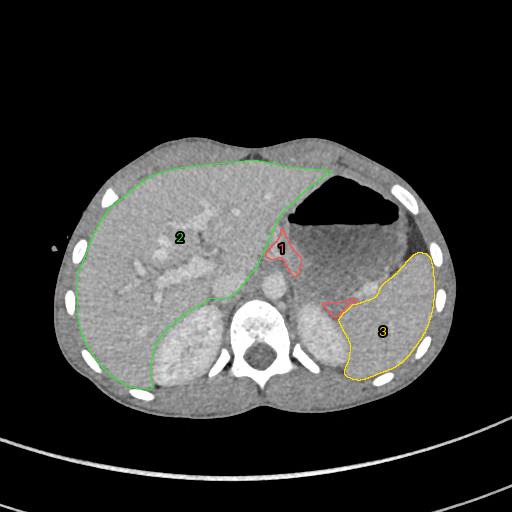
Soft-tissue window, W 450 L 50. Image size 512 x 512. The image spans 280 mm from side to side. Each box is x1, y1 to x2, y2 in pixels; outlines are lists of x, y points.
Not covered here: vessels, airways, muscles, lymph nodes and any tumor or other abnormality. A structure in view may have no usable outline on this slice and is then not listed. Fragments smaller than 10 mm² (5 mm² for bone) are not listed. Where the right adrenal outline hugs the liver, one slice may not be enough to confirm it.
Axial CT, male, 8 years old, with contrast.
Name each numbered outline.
1: pancreas
2: liver
3: spleen
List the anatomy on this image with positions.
Spinal canal: outline [259, 343, 269, 345, 273, 348, 275, 352, 275, 356, 272, 362, 265, 368, 253, 367, 249, 364, 246, 359, 247, 350, 252, 345]
Liver: outline [245, 160, 331, 172, 310, 186, 281, 214, 256, 268, 234, 294, 226, 298, 209, 298, 164, 332, 151, 358, 151, 389, 120, 382, 97, 362, 88, 349, 77, 315, 77, 275, 100, 220, 113, 204, 154, 174, 185, 166]; 90.2 cm²
Spleen: outline [417, 252, 430, 257, 434, 276, 433, 307, 425, 332, 410, 354, 395, 367, 365, 379, 347, 377, 344, 369, 350, 344, 339, 317, 352, 304, 373, 298, 380, 286]; 22.4 cm²
Stomach: outline [335, 173, 362, 180, 396, 201, 404, 214, 407, 245, 400, 263, 386, 279, 365, 283, 344, 299, 323, 301, 310, 296, 301, 287, 304, 260, 288, 237, 283, 217, 310, 189]; 34.2 cm²
Pancreas: outline [281, 228, 283, 229, 290, 245, 301, 257, 299, 273, 296, 276, 293, 276, 290, 273, 284, 261, 280, 257, 270, 259, 265, 255, 266, 251, 279, 237]; outline [351, 298, 357, 298, 357, 300, 350, 303, 339, 315, 335, 317, 332, 316, 322, 305, 323, 302, 340, 302]; 3.4 cm²
Left adrenal gland: x1=293 y1=284 x2=299 y2=316
Right kidney: outline [206, 304, 217, 306, 223, 317, 221, 343, 212, 365, 202, 376, 193, 381, 169, 386, 157, 384, 152, 374, 154, 357, 160, 342, 180, 320]; 12.2 cm²
Left kidney: outline [308, 301, 314, 301, 319, 304, 334, 320, 345, 337, 348, 344, 348, 354, 342, 366, 331, 367, 318, 362, 300, 340, 295, 320, 302, 304]; 7.1 cm²
Bones: x1=66 y1=291 x2=75 y2=313; x1=72 y1=240 x2=86 y2=262; x1=82 y1=351 x2=99 y2=371; x1=102 y1=189 x2=116 y2=206; x1=131 y1=390 x2=152 y2=399; x1=210 y1=350 x2=230 y2=375; outline [252, 300, 260, 300, 277, 310, 283, 319, 290, 346, 288, 357, 291, 368, 284, 373, 270, 376, 263, 384, 247, 376, 237, 376, 232, 371, 233, 351, 230, 340, 232, 320, 236, 312] with a hole [260, 341, 269, 344, 277, 354, 271, 365, 264, 370, 252, 368, 243, 358, 245, 350, 253, 343]; x1=293 y1=345 x2=318 y2=372; x1=374 y1=373 x2=392 y2=385; outline [397, 185, 410, 193, 415, 199, 417, 204, 417, 210, 415, 212, 412, 212, 408, 209, 394, 195, 392, 189]; x1=416 y1=337 x2=429 y2=357; x1=430 y1=244 x2=441 y2=265; x1=436 y1=290 x2=445 y2=310
Skin surface: outline [180, 138, 208, 138, 240, 147, 265, 147, 301, 138, 321, 138, 346, 146, 402, 178, 435, 219, 455, 274, 451, 325, 443, 346, 429, 366, 398, 391, 351, 409, 332, 413, 295, 413, 264, 406, 221, 419, 175, 419, 143, 413, 115, 401, 79, 373, 64, 356, 54, 328, 54, 292, 68, 240, 88, 203, 115, 172, 151, 148]